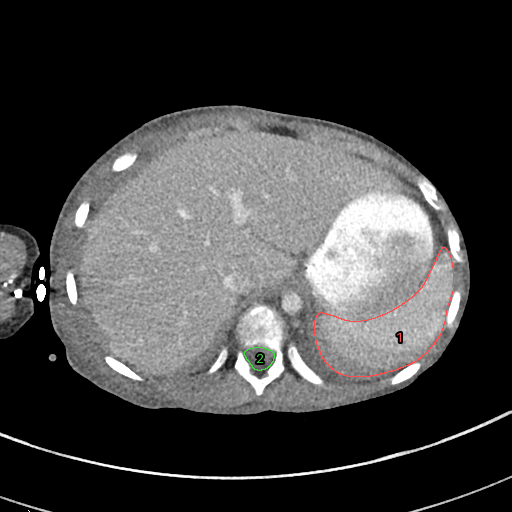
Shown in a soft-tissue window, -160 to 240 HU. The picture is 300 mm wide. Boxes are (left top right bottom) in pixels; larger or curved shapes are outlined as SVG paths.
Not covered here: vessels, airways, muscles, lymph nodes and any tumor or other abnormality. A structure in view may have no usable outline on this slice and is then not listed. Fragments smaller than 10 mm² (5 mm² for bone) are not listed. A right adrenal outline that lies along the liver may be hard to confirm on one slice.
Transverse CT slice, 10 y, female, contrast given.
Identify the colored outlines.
1: spleen
2: spinal canal
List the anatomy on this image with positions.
| Organ or tissue | Where |
|---|---|
| Spinal canal | (244 347 274 370) |
| Liver | outline M228 133L277 136L328 148L388 172L403 187L369 189L348 198L302 258L293 275L281 283L253 288L240 296L210 347L191 365L167 375L143 371L111 352L90 321L81 288V260L86 235L111 195L153 156L183 142Z |
| Spleen | outline M442 247L451 257L453 291L441 333L429 350L408 365L376 375L347 376L333 370L322 358L316 344V315L322 312L360 321L392 310L422 286Z |
| Stomach | outline M374 190L399 191L425 210L432 227L434 255L423 279L406 299L372 317L351 319L331 313L318 303L305 276L304 260L339 209L352 198Z |
| Skeleton | (66 273 77 303); (75 204 88 226); outline M107 357H111L122 363L140 378L134 379L116 371L106 361L105 359Z; (113 155 135 170); (210 351 226 371); outline M260 306L270 310L279 323L281 335L278 347L282 356L281 364L283 369L263 388L262 392L258 394L251 383L240 374L235 365L240 353L249 367V373L260 380L268 376V370L276 359L277 351L275 349L264 345L247 346L241 343L238 338L237 326L240 319L248 310Z; outline M292 346L295 348L299 357L305 365L320 379V383H314L308 380L293 365L288 352Z; (392 363 419 383); (420 182 438 208); (447 292 459 323); (448 231 459 260) |
| Outer skin contour | outline M225 104L318 118L365 132L414 165L444 198L459 226L467 251L468 295L450 342L435 362L407 387L368 401L311 413L270 411L228 415L184 409H150L125 401L78 373L64 356L50 316L41 305L15 332L1 338V224L16 226L40 244H45L74 185L112 145L144 123L164 114Z |